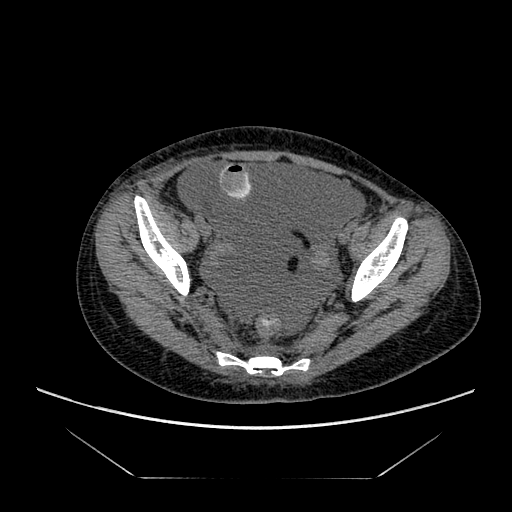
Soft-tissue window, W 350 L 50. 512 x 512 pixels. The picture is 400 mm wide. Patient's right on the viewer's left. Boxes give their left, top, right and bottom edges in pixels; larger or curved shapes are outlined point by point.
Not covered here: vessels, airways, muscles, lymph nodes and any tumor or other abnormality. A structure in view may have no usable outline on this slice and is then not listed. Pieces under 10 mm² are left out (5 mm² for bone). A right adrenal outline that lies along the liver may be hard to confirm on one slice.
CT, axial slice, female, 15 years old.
On this slice:
Gonads (ovaries): left=211, top=243, right=234, bottom=258; left=310, top=250, right=330, bottom=271
Small intestine: left=219, top=162, right=251, bottom=200
Rectum: left=254, top=312, right=280, bottom=339
Bones: outline (137, 196) (145, 200) (160, 233) (184, 260) (189, 277) (189, 288) (187, 293) (182, 294) (176, 289) (145, 250) (140, 237) (134, 205) (134, 199); outline (219, 352) (234, 356) (242, 361) (248, 361) (253, 357) (270, 356) (278, 359) (281, 365) (285, 368) (292, 366) (303, 359) (308, 360) (308, 364) (306, 369) (296, 369) (290, 367) (279, 375) (274, 374) (273, 371) (275, 369) (271, 367) (259, 368) (255, 373) (251, 374) (240, 365) (220, 364) (218, 360); outline (397, 218) (402, 218) (407, 223) (407, 230) (397, 261) (389, 273) (370, 292) (355, 301) (352, 298) (352, 286) (358, 268) (386, 237)
Skin surface: outline (237, 126) (283, 128) (340, 144) (406, 185) (437, 209) (463, 243) (477, 281) (480, 310) (470, 333) (442, 356) (381, 387) (344, 397) (294, 403) (245, 405) (198, 401) (166, 391) (112, 358) (90, 331) (76, 288) (80, 244) (96, 205) (114, 180) (145, 156) (191, 136)